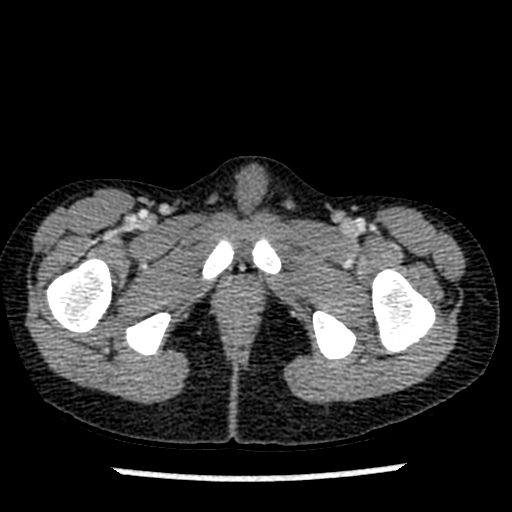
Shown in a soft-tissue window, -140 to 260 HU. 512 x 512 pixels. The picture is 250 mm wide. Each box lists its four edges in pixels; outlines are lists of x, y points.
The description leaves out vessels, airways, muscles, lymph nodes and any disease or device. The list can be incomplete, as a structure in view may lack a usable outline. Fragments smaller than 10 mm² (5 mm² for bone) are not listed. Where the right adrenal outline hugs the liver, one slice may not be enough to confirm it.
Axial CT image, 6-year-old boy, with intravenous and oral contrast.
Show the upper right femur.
Outline (88, 261) (99, 261) (107, 268) (112, 290) (111, 300) (93, 324) (84, 329) (74, 329) (55, 315) (48, 299) (48, 287) (56, 278).
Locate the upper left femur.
Outline (388, 270) (406, 280) (410, 287) (425, 301) (432, 315) (431, 324) (426, 332) (403, 348) (392, 348) (387, 344) (376, 318) (372, 300) (374, 277) (378, 273).
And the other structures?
Remaining bones: left=126, top=313, right=170, bottom=355; outline (223, 240) (230, 245) (233, 251) (232, 259) (230, 263) (215, 276) (207, 278) (204, 276) (203, 266) (216, 246); left=252, top=240, right=281, bottom=273; left=313, top=311, right=355, bottom=359; left=387, top=347, right=393, bottom=352
Body surface (skin): outline (239, 156) (263, 156) (276, 160) (315, 188) (330, 194) (406, 198) (439, 208) (460, 221) (487, 257) (499, 300) (497, 337) (479, 376) (453, 397) (399, 423) (350, 439) (300, 446) (146, 441) (92, 427) (53, 406) (40, 392) (24, 363) (1, 301) (1, 244) (35, 203) (66, 184) (112, 178) (179, 187)